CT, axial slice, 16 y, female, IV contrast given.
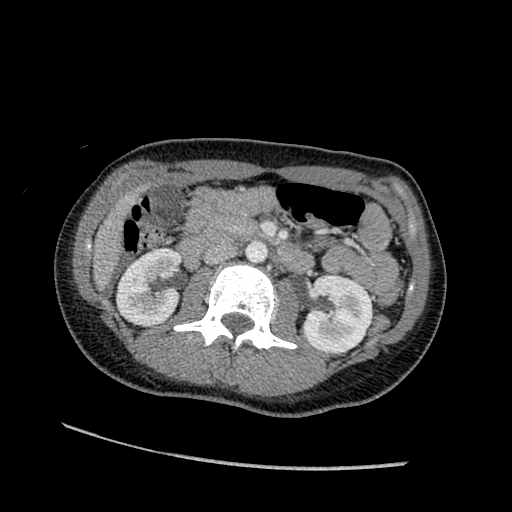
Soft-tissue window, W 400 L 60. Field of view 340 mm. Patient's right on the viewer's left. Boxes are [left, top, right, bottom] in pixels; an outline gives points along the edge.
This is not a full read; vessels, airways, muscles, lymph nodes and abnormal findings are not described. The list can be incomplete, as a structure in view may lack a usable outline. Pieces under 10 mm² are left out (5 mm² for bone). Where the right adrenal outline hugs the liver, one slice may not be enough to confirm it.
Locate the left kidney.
Outline 324,275 339,275 357,283 369,295 372,306 371,323 362,338 354,346 336,353 328,353 313,347 308,342 303,327 310,310 316,308 332,311 337,307 327,297 315,296 313,293 313,282.
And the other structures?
Spinal canal: [221, 312, 253, 332]
Liver: outline 146,183 148,184 146,189 124,217 121,247 117,262 106,285 103,289 99,289 94,283 92,269 94,245 98,228 116,203 128,191
Gallbladder: [150, 182, 183, 223]
Pancreas: [214, 216, 259, 233]
Duodenum: outline 211,229 231,234 260,233 273,236 307,252 313,258 314,264 304,273 294,273 277,261 264,242 259,239 250,239 241,245 226,243 211,244 200,254 197,266 193,270 187,269 176,245 190,236 198,235
Small intestine: outline 286,182 353,192 368,204 377,204 393,232 386,252 399,265 394,284 375,294 346,273 326,271 321,265 325,250 316,253 310,245 315,235 334,238 362,256 368,256 370,251 352,231 304,227 278,213 263,213 255,217 225,214 215,218 206,229 184,237 180,235 197,184 239,189
Large intestine: outline 147,192 152,212 165,225 172,240 169,243 150,248 124,263 122,261 122,252 126,217 136,203; outline 380,314 384,314 390,320 390,327 376,335 367,336 366,334 370,329 374,319; outline 400,279 403,282 403,287 395,302 387,307 380,307 377,303 377,298 391,290
Right kidney: outline 158,248 176,250 181,256 181,262 179,269 173,275 167,279 155,279 150,282 149,286 153,291 175,288 179,293 178,300 163,323 149,326 138,325 125,319 117,307 118,282 133,261
Bones: outline 234,265 259,270 268,278 274,295 269,330 276,337 295,344 294,348 259,348 248,339 242,340 236,346 236,338 255,325 247,314 236,311 225,313 220,318 232,336 229,338 219,335 207,345 199,331 174,329 176,325 203,318 208,310 210,291 218,274 224,268; [409, 285, 413, 289]
Skin surface: outline 172,138 247,138 343,150 389,160 412,176 423,194 437,232 447,284 435,335 421,359 400,382 383,395 360,405 340,407 310,417 268,417 212,401 161,397 137,391 105,374 84,355 64,321 54,282 54,255 64,221 81,194 110,163 139,146